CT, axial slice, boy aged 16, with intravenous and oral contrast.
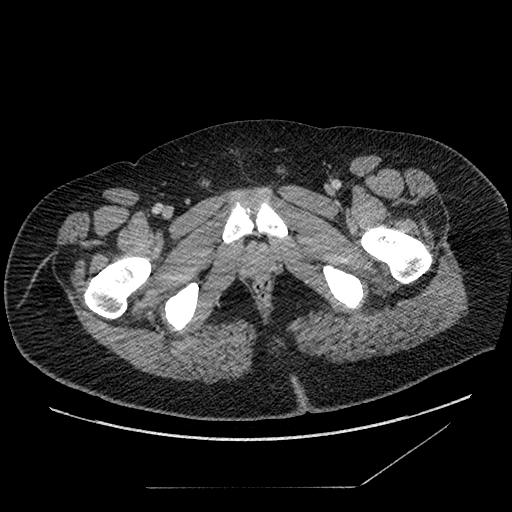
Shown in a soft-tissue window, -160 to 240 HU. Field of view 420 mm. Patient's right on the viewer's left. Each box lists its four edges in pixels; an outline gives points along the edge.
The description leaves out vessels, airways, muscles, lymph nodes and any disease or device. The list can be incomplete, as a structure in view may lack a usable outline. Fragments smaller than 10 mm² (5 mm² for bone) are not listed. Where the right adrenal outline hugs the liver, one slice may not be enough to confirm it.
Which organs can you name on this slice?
Upper right femur, prostate gland, rectum and upper left femur.
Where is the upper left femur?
At left=361, top=228, right=431, bottom=283.
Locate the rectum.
At left=254, top=276, right=271, bottom=299.
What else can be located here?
- Upper right femur: left=85, top=257, right=150, bottom=318
- Prostate gland: left=243, top=243, right=274, bottom=278
- Remaining bones: left=166, top=284, right=197, bottom=329; outline (263, 204) (266, 204) (284, 223) (287, 229) (287, 233) (284, 236) (280, 237) (261, 231) (255, 224) (250, 232) (245, 233) (236, 239) (229, 242) (226, 242) (223, 239) (222, 235) (226, 224) (232, 212) (238, 205) (247, 211) (250, 220) (254, 223); left=324, top=266, right=362, bottom=307
- Body surface (skin): outline (261, 119) (288, 120) (319, 128) (359, 126) (417, 134) (449, 146) (476, 166) (500, 193) (510, 221) (510, 290) (493, 346) (452, 369) (383, 399) (329, 413) (308, 413) (290, 419) (248, 423) (194, 421) (121, 407) (67, 387) (32, 365) (16, 344) (2, 294) (2, 279) (12, 244) (34, 206) (49, 192) (71, 180) (110, 164) (135, 160) (187, 134) (226, 122)